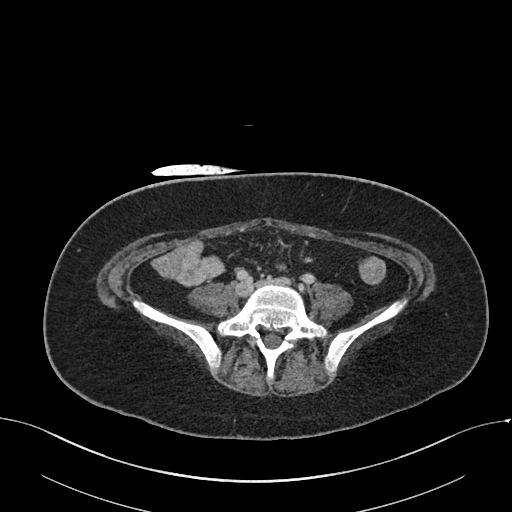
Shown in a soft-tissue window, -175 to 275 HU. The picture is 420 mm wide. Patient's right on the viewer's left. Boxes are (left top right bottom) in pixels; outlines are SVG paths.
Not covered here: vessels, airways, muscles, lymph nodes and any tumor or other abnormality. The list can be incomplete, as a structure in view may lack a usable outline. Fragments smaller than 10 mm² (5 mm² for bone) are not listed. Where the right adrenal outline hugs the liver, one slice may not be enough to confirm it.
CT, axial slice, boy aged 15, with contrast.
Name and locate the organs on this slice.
Small bowel at outline M195 240H202L204 243L198 257L201 259L213 254L217 255L225 266L223 273L209 277L199 285L186 286L175 279H167L160 276L150 265V262L154 258L166 254L182 244Z. Large bowel at (275 262 287 271); outline M368 256H376L382 259L386 264V275L384 279L375 285H371L363 281L359 275L358 265L361 260Z. Bone at outline M136 302L145 304L175 320L200 326L203 328L210 335L219 351L218 364L215 366L210 365L201 348L184 331L173 325L162 321H157L145 315L135 305Z; outline M270 285L282 286L294 291L301 299L308 319L324 330L321 335L291 339L290 347L277 356L271 376L268 374L266 358L258 346L256 337L249 333L230 335L218 328L222 322L237 315L259 288Z with a hole M259 323L267 327L289 326L291 331L279 347L271 350L263 344L255 329Z; outline M396 302H404V304L391 317L372 325L360 333L346 348L339 359L336 367L333 370H330L326 366V357L329 348L336 336L343 332L353 330L368 323Z. The body surface (skin) is at outline M321 172L371 180L416 196L448 218L467 241L485 283L489 321L479 358L462 381L412 407L350 429L302 439L259 441L196 437L121 415L87 401L56 374L44 343L42 323L46 294L66 243L93 212L118 196L153 184L211 176Z.